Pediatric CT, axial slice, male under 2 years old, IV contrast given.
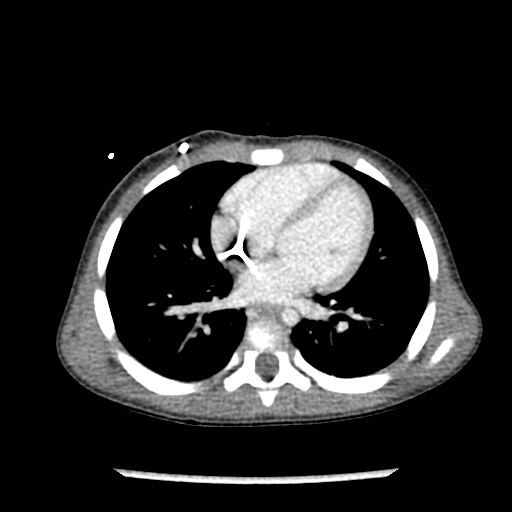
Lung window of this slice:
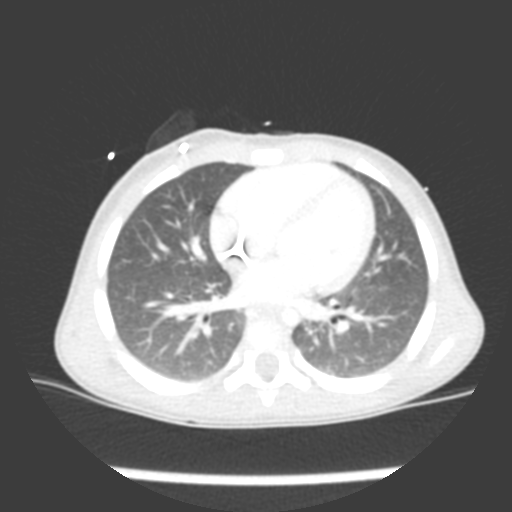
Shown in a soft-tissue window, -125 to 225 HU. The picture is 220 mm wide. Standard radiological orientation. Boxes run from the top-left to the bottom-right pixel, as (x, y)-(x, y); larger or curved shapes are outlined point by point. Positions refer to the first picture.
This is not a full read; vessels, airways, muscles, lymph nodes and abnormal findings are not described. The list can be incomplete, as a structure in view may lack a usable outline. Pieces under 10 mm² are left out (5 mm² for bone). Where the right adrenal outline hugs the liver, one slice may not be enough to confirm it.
Anatomy:
Right lung: outline (211, 162) (251, 167) (222, 193) (209, 221) (211, 249) (228, 273) (231, 286) (225, 295) (169, 305) (164, 313) (181, 320) (194, 316) (193, 332) (200, 331) (208, 336) (211, 327) (207, 317) (215, 312) (232, 310) (242, 317) (242, 332) (228, 360) (220, 368) (205, 375) (183, 378) (150, 367) (123, 343) (108, 300) (107, 271) (120, 230) (137, 205) (162, 184) (195, 166) with a hole (193, 237) (199, 240) (205, 256) (203, 260) (191, 250)
Heart: outline (301, 162) (329, 164) (361, 186) (372, 213) (372, 233) (367, 250) (352, 276) (326, 295) (298, 306) (265, 300) (245, 301) (238, 294) (233, 277) (211, 242) (211, 223) (216, 208) (226, 191) (247, 174) (262, 168)
Vertebral canal: (257, 355)-(277, 377)
Esophagus: (257, 305)-(280, 313)
Left lung: outline (343, 167) (372, 178) (396, 197) (415, 228) (427, 268) (425, 305) (403, 349) (381, 367) (346, 376) (312, 364) (292, 339) (293, 330) (299, 324) (306, 326) (310, 333) (309, 326) (318, 323) (326, 325) (331, 335) (341, 335) (352, 323) (372, 319) (353, 305) (341, 306) (338, 298) (363, 265) (375, 234) (375, 214) (370, 195)
Bone: outline (97, 290) (100, 290) (104, 293) (109, 308) (109, 312) (113, 323) (113, 333) (110, 338) (108, 338) (104, 334) (96, 317) (94, 307) (94, 294); outline (117, 218) (121, 220) (121, 223) (111, 248) (105, 268) (102, 274) (100, 275) (98, 272) (98, 254) (100, 247) (106, 232); outline (119, 352) (127, 355) (155, 374) (183, 384) (198, 384) (198, 388) (194, 392) (177, 395) (159, 394) (152, 391) (140, 383) (128, 372) (118, 357); outline (173, 165) (179, 172) (176, 175) (163, 181) (149, 191) (145, 193) (144, 192) (146, 186) (157, 175); outline (246, 351) (256, 351) (258, 353) (254, 359) (254, 371) (266, 384) (269, 384) (279, 371) (279, 359) (275, 353) (277, 351) (281, 351) (287, 354) (290, 365) (309, 380) (309, 387) (303, 390) (287, 381) (275, 387) (262, 388) (245, 382) (235, 389) (229, 391) (226, 389) (224, 381) (243, 365); (227, 354)-(238, 368); (249, 326)-(274, 351); (252, 149)-(282, 164); (259, 390)-(276, 405); outline (296, 351) (310, 366) (328, 376) (333, 376) (341, 379) (351, 379) (387, 374) (389, 377) (380, 387) (363, 393) (345, 393) (332, 391) (321, 386) (312, 376) (296, 364) (294, 360); (355, 158)-(388, 184); outline (431, 303) (434, 304) (435, 311) (430, 332) (417, 353) (412, 358) (410, 358) (408, 356) (408, 348) (410, 341) (426, 309); outline (416, 219) (419, 219) (424, 223) (431, 236) (436, 250) (437, 274) (435, 279) (433, 279) (430, 275) (428, 263) (418, 233); (432, 339)-(452, 362)
Body surface (skin): outline (203, 131) (329, 136) (370, 148) (403, 169) (431, 204) (479, 315) (479, 342) (464, 366) (437, 387) (381, 413) (344, 421) (259, 427) (195, 425) (143, 415) (111, 403) (75, 380) (60, 359) (57, 332) (84, 243) (98, 211) (115, 186) (141, 160) (179, 139)